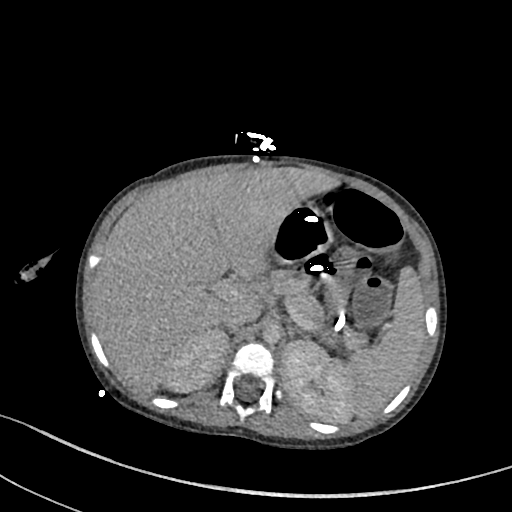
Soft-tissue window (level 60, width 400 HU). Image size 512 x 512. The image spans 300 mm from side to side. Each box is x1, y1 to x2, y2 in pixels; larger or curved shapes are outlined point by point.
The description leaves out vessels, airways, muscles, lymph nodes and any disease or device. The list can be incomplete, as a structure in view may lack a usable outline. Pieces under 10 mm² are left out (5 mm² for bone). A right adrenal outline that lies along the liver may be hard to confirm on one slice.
Transverse CT slice, 3-year-old male, contrast given.
Anatomy:
Vertebral canal: x1=234 y1=375 x2=263 y2=402. Liver: outline [262, 167, 303, 168, 327, 174, 342, 183, 293, 204, 278, 219, 267, 249, 261, 315, 254, 322, 233, 331, 211, 325, 188, 336, 161, 358, 156, 372, 158, 387, 155, 393, 151, 397, 140, 395, 109, 360, 94, 326, 93, 279, 110, 232, 136, 200, 156, 188, 203, 175]. The spleen is at outline [403, 267, 413, 270, 421, 288, 424, 308, 421, 352, 399, 391, 376, 413, 360, 418, 355, 411, 356, 385, 348, 368, 348, 359, 383, 341, 394, 320]. Stomach: outline [304, 204, 317, 208, 325, 216, 332, 231, 332, 243, 299, 261, 284, 264, 276, 258, 272, 249, 274, 233, 278, 224, 289, 210]. Pancreas at outline [279, 269, 297, 271, 305, 278, 308, 283, 309, 293, 323, 306, 325, 320, 322, 324, 316, 324, 300, 315, 294, 310, 292, 302, 287, 296, 275, 292, 272, 289, 270, 284, 270, 275, 274, 270]. The small bowel is at outline [341, 242, 371, 254, 374, 261, 373, 271, 357, 280, 350, 299, 352, 320, 358, 329, 369, 334, 371, 344, 345, 358, 328, 349, 315, 337, 315, 333, 327, 323, 326, 306, 311, 290, 307, 277, 294, 267]. The large bowel is at outline [346, 186, 359, 188, 377, 197, 400, 217, 406, 232, 406, 240, 401, 250, 401, 261, 395, 267, 388, 266, 376, 253, 345, 238, 335, 228, 318, 202, 318, 197, 325, 192]; x1=353 y1=274 x2=393 y2=330. Right kidney: outline [211, 328, 223, 331, 229, 340, 225, 358, 218, 371, 204, 386, 195, 391, 178, 392, 168, 389, 161, 381, 159, 374, 165, 357, 188, 339]. Left kidney: outline [297, 339, 312, 341, 331, 357, 343, 361, 354, 386, 354, 410, 347, 423, 312, 421, 300, 414, 289, 401, 281, 382, 279, 358, 283, 346]. Bone: x1=90 y1=256 x2=97 y2=265; x1=92 y1=337 x2=107 y2=364; x1=154 y1=398 x2=175 y2=407; x1=221 y1=371 x2=237 y2=403; outline [249, 344, 258, 344, 262, 346, 268, 351, 272, 360, 271, 369, 268, 373, 268, 376, 273, 382, 271, 389, 271, 403, 268, 411, 260, 407, 260, 399, 266, 388, 264, 378, 261, 375, 251, 371, 240, 371, 237, 369, 234, 363, 239, 350]; x1=237 y1=407 x2=251 y2=416; x1=276 y1=391 x2=280 y2=397; x1=312 y1=423 x2=335 y2=433; x1=386 y1=388 x2=408 y2=411; x1=426 y1=309 x2=435 y2=333. Body surface (skin): outline [253, 150, 328, 162, 378, 180, 418, 213, 437, 246, 445, 281, 447, 314, 443, 346, 435, 372, 421, 397, 399, 421, 355, 445, 334, 449, 292, 449, 238, 437, 202, 435, 165, 425, 131, 411, 111, 398, 100, 385, 84, 351, 75, 311, 76, 278, 86, 239, 105, 206, 128, 185, 172, 164].